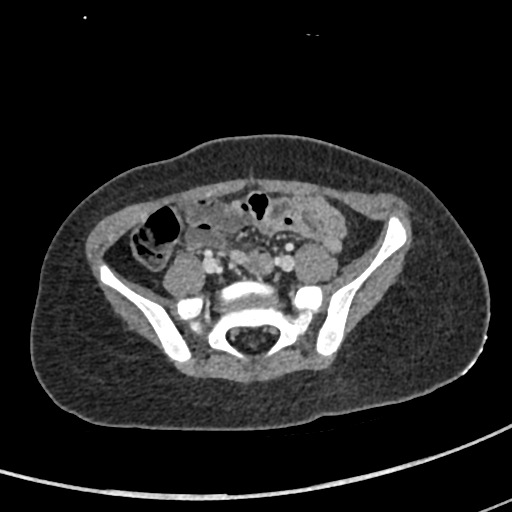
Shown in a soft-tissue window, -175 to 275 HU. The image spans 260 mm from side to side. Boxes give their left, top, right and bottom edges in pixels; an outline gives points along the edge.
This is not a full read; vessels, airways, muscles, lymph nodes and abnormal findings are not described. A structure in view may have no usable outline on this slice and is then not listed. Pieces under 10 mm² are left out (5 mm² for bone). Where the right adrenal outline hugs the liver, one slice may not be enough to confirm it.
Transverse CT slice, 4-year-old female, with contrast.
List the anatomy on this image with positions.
The small intestine is at outline (251, 191) (263, 191) (271, 197) (321, 196) (337, 208) (343, 218) (346, 235) (341, 241) (342, 249) (333, 252) (319, 240) (291, 230) (267, 235) (252, 224) (228, 232) (226, 242) (231, 248) (248, 252) (262, 246) (269, 252) (273, 269) (266, 275) (257, 276) (217, 247) (187, 243) (184, 238) (185, 221) (177, 204) (179, 201) (212, 198) (225, 204) (243, 200). Large intestine: outline (163, 204) (170, 204) (177, 209) (183, 221) (183, 230) (167, 264) (160, 271) (152, 271) (134, 257) (130, 240) (134, 228) (153, 209). The bones are at outline (102, 266) (105, 266) (127, 288) (156, 303) (165, 311) (187, 347) (190, 354) (188, 359) (181, 362) (178, 361) (165, 351) (156, 331) (143, 311) (121, 292) (102, 281) (100, 277) (100, 268); outline (193, 298) (201, 299) (201, 307) (196, 315) (185, 319) (178, 313) (177, 305) (181, 300); left=192, top=324, right=197, bottom=329; outline (306, 287) (319, 289) (321, 303) (316, 310) (310, 311) (311, 318) (306, 328) (296, 336) (292, 343) (269, 354) (280, 337) (280, 330) (274, 325) (264, 323) (260, 325) (237, 325) (230, 327) (225, 332) (226, 341) (241, 357) (212, 347) (210, 344) (208, 337) (210, 333) (224, 316) (232, 312) (271, 308) (292, 323) (307, 311) (306, 308) (299, 308) (294, 303) (296, 293); outline (238, 282) (255, 282) (268, 287) (271, 291) (269, 293) (250, 292) (239, 297) (226, 300) (222, 295) (223, 290); outline (392, 217) (397, 218) (405, 230) (405, 241) (385, 258) (355, 290) (349, 304) (343, 335) (336, 349) (329, 355) (320, 353) (317, 350) (317, 341) (320, 330) (328, 315) (331, 297) (339, 289) (360, 276) (369, 267) (382, 246) (388, 223). Skin surface: outline (253, 134) (305, 136) (347, 148) (411, 175) (442, 202) (474, 247) (489, 287) (487, 335) (473, 365) (455, 381) (421, 397) (283, 429) (123, 429) (94, 425) (61, 408) (40, 384) (30, 354) (30, 329) (40, 272) (46, 252) (61, 224) (88, 195) (127, 170) (169, 158) (209, 140).